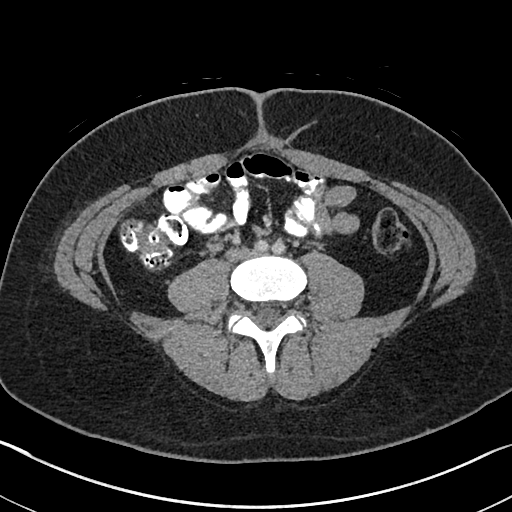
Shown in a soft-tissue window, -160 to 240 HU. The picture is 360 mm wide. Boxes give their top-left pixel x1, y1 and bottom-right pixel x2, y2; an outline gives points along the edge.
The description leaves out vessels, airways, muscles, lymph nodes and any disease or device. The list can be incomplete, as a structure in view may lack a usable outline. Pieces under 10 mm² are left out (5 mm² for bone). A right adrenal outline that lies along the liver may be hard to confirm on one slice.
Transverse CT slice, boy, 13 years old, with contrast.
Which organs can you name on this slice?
Small intestine and large intestine.
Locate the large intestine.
Outline [159, 213, 172, 214, 180, 218, 187, 226, 188, 239, 183, 245, 175, 248, 173, 265, 165, 271, 155, 273, 125, 252, 118, 232, 122, 221, 129, 216, 138, 216, 145, 219]; x1=371 y1=206 x2=410 y2=256.
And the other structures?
- Small intestine: outline [251, 152, 268, 153, 294, 168, 324, 176, 329, 187, 353, 186, 356, 196, 344, 209, 359, 216, 359, 228, 348, 235, 330, 235, 317, 240, 293, 237, 284, 231, 284, 214, 303, 191, 292, 182, 259, 180, 249, 174, 247, 181, 252, 207, 243, 226, 203, 236, 195, 233, 181, 217, 165, 209, 163, 192, 167, 186, 219, 172, 219, 185, 214, 191, 204, 194, 199, 202, 206, 208, 230, 213, 236, 196, 226, 182, 224, 171, 235, 159]
- Bones: x1=229 y1=315 x2=239 y2=326; outline [263, 256, 284, 258, 296, 264, 305, 275, 306, 283, 303, 289, 294, 297, 285, 300, 250, 300, 239, 295, 232, 288, 230, 282, 233, 272, 244, 262]; outline [291, 315, 299, 322, 301, 325, 301, 329, 298, 329, 294, 332, 288, 332, 282, 336, 275, 351, 274, 369, 273, 371, 269, 372, 266, 369, 266, 360, 264, 353, 258, 342, 249, 335, 233, 331, 232, 328, 242, 318, 247, 317, 262, 331, 270, 332]
- Skin surface: outline [218, 86, 254, 91, 299, 88, 363, 94, 401, 108, 447, 138, 461, 152, 510, 211, 510, 393, 431, 435, 370, 453, 317, 461, 198, 463, 150, 455, 80, 435, 27, 409, 1, 388, 1, 267, 22, 212, 42, 178, 77, 140, 106, 120, 159, 98]